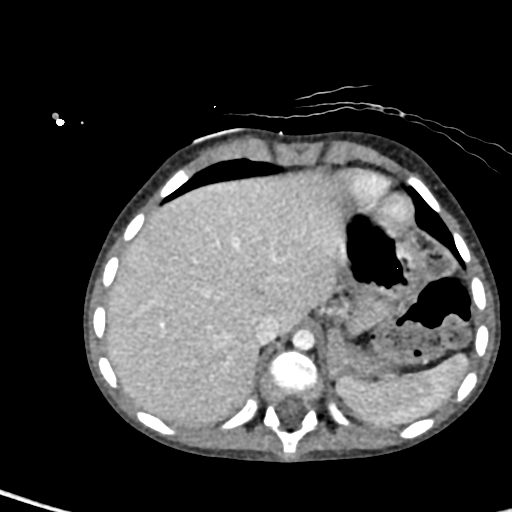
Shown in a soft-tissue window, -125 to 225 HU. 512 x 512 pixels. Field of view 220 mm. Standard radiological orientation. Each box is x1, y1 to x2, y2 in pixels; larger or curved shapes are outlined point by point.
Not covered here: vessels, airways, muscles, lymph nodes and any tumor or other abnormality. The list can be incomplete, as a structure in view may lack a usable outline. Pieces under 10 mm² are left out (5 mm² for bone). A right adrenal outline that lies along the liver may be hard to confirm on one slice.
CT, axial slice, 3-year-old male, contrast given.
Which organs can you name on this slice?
Spinal canal, right lung, left lung, heart, liver, spleen, stomach, small intestine and large intestine.
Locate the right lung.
Outline [232, 160, 248, 160, 250, 162, 264, 163, 273, 167, 273, 170, 269, 173, 261, 173, 256, 175, 247, 175, 243, 177, 212, 181, 210, 183, 205, 183, 188, 189, 175, 196, 173, 195, 180, 187, 199, 172, 215, 164, 221, 162, 229, 162].
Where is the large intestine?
Outline [431, 249, 442, 250, 459, 269, 468, 286, 473, 308, 471, 340, 461, 349, 424, 363, 397, 365, 371, 350, 369, 335, 416, 291, 422, 271, 419, 257].
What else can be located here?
Spinal canal: outline [290, 397, 298, 399, 304, 405, 303, 417, 297, 423, 287, 423, 283, 421, 278, 415, 278, 406, 280, 402, 283, 399]
Left lung: outline [420, 201, 424, 202, 442, 222, 451, 237, 455, 252, 419, 225, 417, 218, 417, 208, 418, 203]
Heart: outline [350, 167, 363, 167, 378, 171, 394, 180, 407, 193, 413, 206, 413, 222, 408, 230, 398, 231, 375, 213, 348, 203, 340, 196, 332, 174, 338, 169]
Liver: outline [310, 171, 324, 174, 323, 196, 338, 231, 337, 273, 331, 293, 285, 335, 280, 333, 280, 322, 273, 316, 263, 317, 258, 322, 254, 329, 258, 354, 251, 389, 242, 406, 229, 416, 207, 425, 188, 427, 170, 423, 138, 406, 120, 383, 107, 349, 107, 296, 132, 240, 157, 209, 200, 188]
Spleen: outline [459, 353, 466, 355, 467, 368, 455, 391, 437, 409, 411, 421, 393, 425, 372, 423, 352, 410, 335, 387, 340, 378, 384, 381, 422, 372]
Stomach: outline [331, 329, 342, 332, 345, 341, 348, 344, 366, 351, 396, 369, 378, 376, 342, 375, 334, 379, 330, 378, 327, 361, 327, 334]; outline [342, 205, 357, 207, 372, 214, 411, 244, 419, 263, 419, 278, 399, 301, 383, 295, 353, 295, 342, 287, 339, 275, 341, 232, 333, 212, 335, 207]
Small intestine: outline [354, 297, 362, 299, 382, 297, 392, 302, 394, 306, 376, 324, 360, 335, 352, 337, 344, 330, 343, 325, 348, 316, 351, 300]
Skeleton: x1=93 y1=307 x2=105 y2=336; x1=99 y1=358 x2=116 y2=386; x1=103 y1=257 x2=118 y2=285; x1=124 y1=214 x2=143 y2=240; x1=138 y1=412 x2=173 y2=433; x1=161 y1=171 x2=187 y2=196; x1=223 y1=400 x2=256 y2=428; outline [269, 407, 273, 408, 279, 422, 276, 427, 277, 430, 288, 434, 296, 432, 302, 428, 302, 422, 310, 411, 313, 411, 315, 414, 315, 425, 312, 429, 304, 433, 297, 441, 294, 451, 284, 451, 283, 442, 277, 432, 271, 426, 265, 424, 264, 419]; outline [288, 352, 297, 352, 301, 354, 309, 359, 315, 368, 315, 380, 312, 383, 305, 385, 301, 389, 280, 385, 274, 374, 272, 373, 273, 362, 281, 354]; x1=330 y1=405 x2=347 y2=424; x1=402 y1=419 x2=432 y2=437; outline [411, 178, 415, 178, 421, 182, 436, 201, 439, 210, 434, 209, 409, 182]; x1=454 y1=234 x2=469 y2=261; x1=458 y1=373 x2=476 y2=400; x1=472 y1=278 x2=485 y2=308; x1=475 y1=326 x2=488 y2=355
Outer skin contour: outline [240, 126, 290, 132, 353, 130, 385, 136, 421, 157, 460, 206, 481, 245, 497, 287, 500, 339, 493, 368, 483, 389, 465, 412, 438, 433, 411, 447, 363, 458, 303, 463, 234, 460, 187, 453, 159, 443, 123, 419, 102, 394, 86, 356, 83, 312, 88, 281, 110, 228, 135, 193, 174, 153, 202, 136]